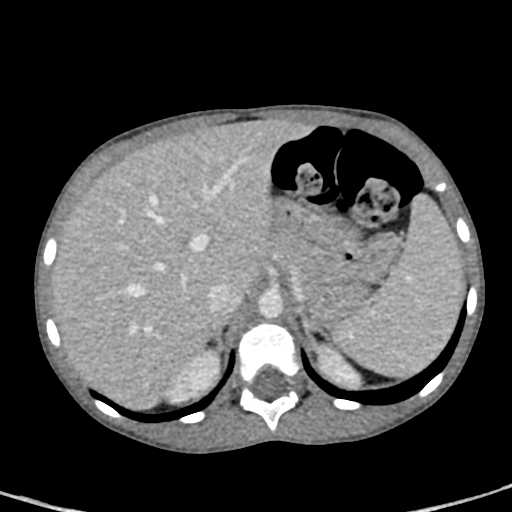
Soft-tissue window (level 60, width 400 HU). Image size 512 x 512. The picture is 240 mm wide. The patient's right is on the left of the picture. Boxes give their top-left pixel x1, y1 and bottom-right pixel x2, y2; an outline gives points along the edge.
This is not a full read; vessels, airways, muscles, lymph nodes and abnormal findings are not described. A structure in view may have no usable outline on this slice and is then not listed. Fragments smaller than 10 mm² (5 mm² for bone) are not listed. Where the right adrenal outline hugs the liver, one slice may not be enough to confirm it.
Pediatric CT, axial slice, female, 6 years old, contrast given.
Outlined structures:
| Structure | Location |
|---|---|
| Liver | outline [257, 120, 285, 120, 312, 126, 301, 135, 283, 139, 271, 153, 267, 170, 268, 223, 257, 280, 229, 320, 214, 323, 197, 344, 197, 350, 171, 374, 153, 406, 143, 409, 126, 406, 87, 382, 73, 366, 62, 342, 54, 310, 53, 281, 66, 221, 88, 186, 107, 167, 134, 150, 183, 132] |
| Right lung | outline [214, 391, 214, 395, 205, 406, 173, 419, 164, 419, 160, 421, 144, 421, 132, 418, 124, 414, 119, 409, 123, 409, 125, 411, 129, 411, 136, 414, 142, 414, 145, 416, 168, 414, 170, 412, 182, 410, 189, 406, 197, 404] |
| Right kidney | x1=163 y1=350 x2=220 y2=404 |
| Right adrenal gland | x1=199 y1=325 x2=223 y2=353 |
| Spinal canal | x1=253 y1=368 x2=285 y2=398 |
| Stomach | outline [275, 194, 287, 196, 310, 210, 339, 216, 364, 233, 395, 231, 401, 238, 397, 258, 375, 285, 324, 283, 312, 254, 289, 237, 283, 237, 277, 243, 279, 261, 265, 247] |
| Large intestine | outline [318, 124, 358, 128, 393, 144, 423, 170, 427, 181, 425, 192, 414, 194, 391, 226, 371, 229, 334, 211, 306, 205, 274, 188, 269, 170, 277, 146, 287, 139, 306, 135] |
| Pancreas | outline [283, 240, 294, 242, 309, 254, 322, 285, 336, 287, 366, 286, 371, 289, 369, 299, 331, 328, 318, 323, 310, 314, 300, 281, 298, 264, 280, 248, 280, 243] |
| Left adrenal gland | outline [299, 306, 303, 308, 303, 314, 311, 323, 320, 326, 326, 332, 336, 350, 331, 346, 326, 338, 319, 331, 312, 330, 310, 333, 318, 344, 317, 351, 314, 351, 306, 335, 300, 314, 296, 309, 296, 307] |
| Left lung | outline [460, 319, 461, 325, 455, 346, 441, 370, 418, 391, 398, 401, 392, 401, 390, 403, 363, 403, 356, 399, 339, 397, 322, 388, 311, 376, 308, 369, 309, 367, 312, 372, 324, 382, 344, 392, 370, 392, 373, 390, 393, 388, 422, 373, 440, 357, 457, 330] |
| Left kidney | outline [322, 343, 329, 346, 360, 374, 362, 379, 362, 385, 360, 388, 349, 389, 342, 387, 330, 380, 318, 369, 317, 358, 320, 351, 320, 345] |
| Spleen | outline [419, 193, 426, 194, 435, 203, 455, 237, 463, 264, 463, 298, 451, 333, 438, 353, 416, 371, 391, 377, 346, 356, 338, 349, 332, 334, 377, 296, 386, 284, 403, 250, 411, 203] |
| Bones | x1=44 y1=239 x2=56 y2=264; x1=47 y1=320 x2=59 y2=345; x1=95 y1=401 x2=119 y2=417; x1=181 y1=412 x2=203 y2=423; x1=239 y1=324 x2=298 y2=380; outline [245, 389, 247, 389, 254, 398, 269, 404, 283, 396, 288, 397, 290, 392, 292, 391, 297, 396, 297, 400, 292, 407, 284, 411, 279, 416, 275, 428, 271, 429, 262, 416, 256, 412, 245, 409, 240, 403, 242, 393]; x1=334 y1=399 x2=359 y2=409; x1=420 y1=374 x2=442 y2=396; x1=436 y1=183 x2=445 y2=190; x1=457 y1=219 x2=469 y2=241; x1=467 y1=288 x2=476 y2=314 |
| Skin surface | outline [283, 104, 335, 106, 389, 116, 413, 131, 447, 169, 473, 221, 484, 279, 481, 318, 461, 367, 446, 390, 421, 412, 387, 431, 350, 442, 313, 445, 275, 441, 230, 451, 183, 453, 149, 445, 106, 426, 88, 413, 64, 387, 44, 353, 36, 323, 36, 254, 42, 231, 60, 191, 93, 150, 137, 126, 200, 110] |